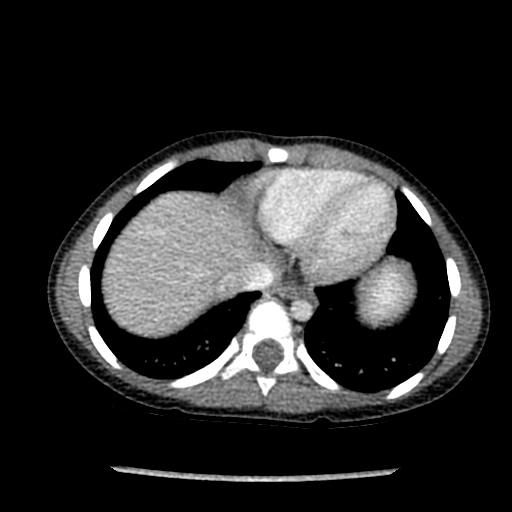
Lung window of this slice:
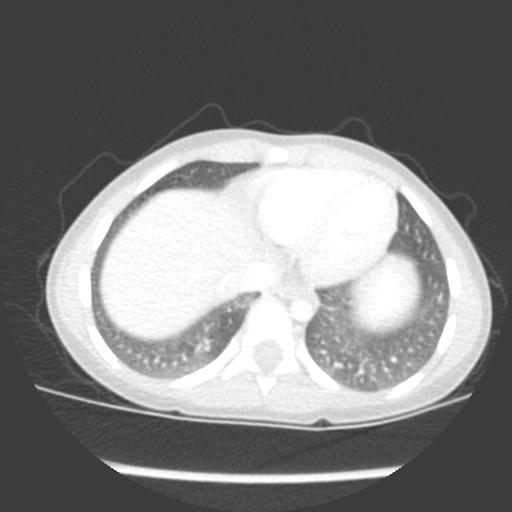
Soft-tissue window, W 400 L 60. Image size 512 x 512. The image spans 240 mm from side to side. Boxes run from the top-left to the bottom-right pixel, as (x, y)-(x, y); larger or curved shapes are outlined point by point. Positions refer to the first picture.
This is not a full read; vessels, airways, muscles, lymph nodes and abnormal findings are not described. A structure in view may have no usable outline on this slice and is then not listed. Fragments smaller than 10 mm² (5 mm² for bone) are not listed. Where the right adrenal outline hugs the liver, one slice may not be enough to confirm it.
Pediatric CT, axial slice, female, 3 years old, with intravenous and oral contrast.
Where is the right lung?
Outline (198, 159) (256, 162) (259, 166) (235, 177) (222, 189) (169, 189) (158, 193) (138, 209) (119, 230) (105, 255) (99, 280) (103, 306) (119, 329) (138, 338) (160, 340) (177, 335) (211, 309) (241, 294) (252, 297) (240, 328) (214, 359) (176, 377) (148, 376) (121, 361) (100, 334) (92, 312) (90, 273) (96, 252) (122, 209) (167, 173).
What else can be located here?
Vertebral canal: (251, 339)-(284, 369)
Left lung: outline (398, 193) (407, 199) (428, 226) (443, 258) (449, 288) (447, 317) (432, 355) (416, 372) (394, 385) (376, 391) (361, 391) (334, 379) (312, 358) (305, 342) (305, 329) (320, 305) (316, 291) (343, 283) (350, 284) (349, 303) (353, 319) (366, 330) (391, 330) (411, 315) (419, 296) (418, 275) (408, 258) (388, 251) (397, 229)
Heart: outline (281, 167) (354, 169) (369, 172) (388, 183) (393, 191) (396, 222) (380, 254) (348, 278) (324, 285) (308, 283) (297, 262) (267, 242) (248, 206) (246, 187) (263, 173)
Esophagus: (276, 282)-(299, 300)
Liver: outline (178, 189) (213, 192) (234, 202) (259, 236) (268, 262) (252, 260) (245, 263) (238, 273) (239, 290) (177, 331) (158, 338) (139, 337) (121, 328) (107, 309) (102, 288) (104, 263) (125, 226) (157, 196)
Stomach: (361, 263)-(410, 325)
Bone: (78, 266)-(90, 305); outline (91, 327) (93, 327) (97, 331) (106, 346) (113, 354) (115, 362) (118, 365) (118, 367) (114, 367) (98, 351) (90, 336) (89, 329); (93, 214)-(111, 247); outline (170, 162) (173, 164) (170, 169) (144, 189) (140, 191) (137, 190) (140, 183) (150, 173); outline (234, 339) (238, 344) (237, 351) (222, 365) (213, 376) (202, 382) (186, 387) (178, 387) (174, 385) (176, 381) (196, 372) (217, 359) (232, 343); outline (270, 301) (278, 305) (288, 319) (290, 326) (288, 337) (293, 342) (293, 357) (296, 362) (296, 368) (284, 373) (278, 373) (275, 369) (284, 358) (284, 349) (277, 340) (265, 337) (256, 342) (252, 347) (251, 357) (258, 367) (256, 370) (245, 367) (229, 377) (223, 378) (222, 374) (242, 352) (245, 335) (251, 332) (249, 319) (252, 312) (260, 304); (258, 377)-(274, 394); (268, 148)-(287, 161); outline (300, 344) (303, 345) (305, 351) (312, 361) (336, 385) (333, 389) (321, 385) (311, 376) (305, 364) (297, 355) (296, 352); (388, 374)-(421, 398); outline (405, 188) (410, 191) (422, 203) (429, 215) (429, 223) (422, 218) (407, 197) (404, 192); (438, 317)-(455, 352); (447, 259)-(460, 294)
Body surface (skin): outline (221, 130) (325, 135) (358, 142) (395, 160) (440, 201) (474, 250) (489, 295) (489, 326) (483, 347) (455, 387) (428, 404) (394, 415) (361, 421) (294, 423) (203, 416) (142, 405) (107, 387) (75, 359) (55, 327) (48, 304) (49, 271) (62, 240) (86, 208) (130, 168) (175, 142)